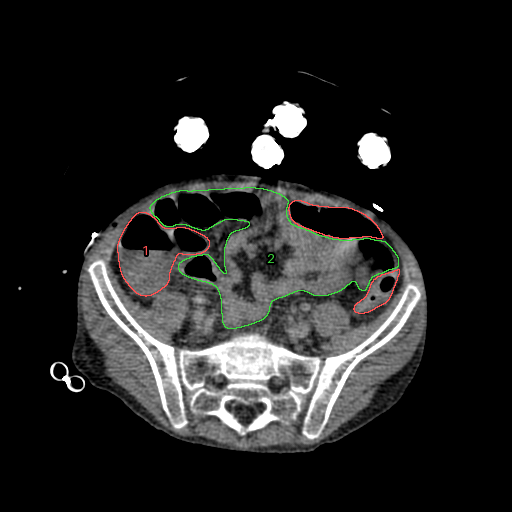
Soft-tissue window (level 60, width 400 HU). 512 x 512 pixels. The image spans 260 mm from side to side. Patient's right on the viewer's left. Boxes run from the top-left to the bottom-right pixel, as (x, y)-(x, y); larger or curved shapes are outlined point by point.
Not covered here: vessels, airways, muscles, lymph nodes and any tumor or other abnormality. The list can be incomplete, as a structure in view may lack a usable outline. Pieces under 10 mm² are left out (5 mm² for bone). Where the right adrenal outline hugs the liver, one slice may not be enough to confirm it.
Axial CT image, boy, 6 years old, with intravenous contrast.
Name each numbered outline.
1: large intestine
2: small intestine
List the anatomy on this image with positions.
- Large intestine: outline (138, 212) (150, 214) (165, 228) (189, 228) (209, 240) (208, 248) (201, 253) (179, 253) (171, 267) (167, 284) (146, 296) (136, 293) (123, 278) (117, 252) (117, 244) (124, 228); outline (294, 200) (301, 200) (319, 206) (348, 207) (357, 210) (369, 217) (377, 225) (383, 237) (338, 238) (305, 228) (295, 223) (290, 217) (288, 207); outline (397, 269) (399, 269) (399, 274) (389, 299) (385, 303) (368, 312) (355, 312) (353, 309) (354, 305) (366, 295) (373, 279) (381, 274) (391, 272)
- Small intestine: outline (244, 187) (263, 188) (281, 194) (288, 200) (286, 214) (290, 222) (316, 234) (340, 240) (370, 238) (385, 241) (397, 255) (398, 266) (373, 276) (365, 290) (359, 289) (354, 281) (328, 295) (298, 290) (273, 300) (263, 319) (241, 327) (225, 327) (217, 288) (182, 274) (178, 264) (191, 256) (208, 254) (225, 273) (226, 240) (231, 232) (249, 223) (225, 219) (205, 230) (185, 224) (165, 226) (149, 207) (161, 196) (179, 190)
- Skeleton: outline (97, 259) (104, 261) (105, 271) (113, 290) (137, 324) (154, 339) (173, 348) (183, 410) (187, 421) (183, 427) (177, 428) (168, 421) (149, 360) (136, 341) (114, 320) (102, 304) (89, 271) (90, 265); outline (249, 336) (256, 336) (267, 344) (305, 358) (317, 358) (319, 363) (311, 387) (299, 405) (260, 428) (248, 429) (267, 409) (263, 401) (247, 403) (237, 396) (226, 400) (223, 407) (242, 427) (238, 431) (217, 415) (198, 413) (191, 406) (193, 394) (180, 373) (180, 353) (184, 350) (199, 352); outline (409, 285) (415, 286) (420, 294) (403, 325) (389, 340) (362, 358) (352, 368) (331, 407) (319, 436) (314, 439) (305, 438) (302, 434) (304, 417) (310, 408) (326, 359) (347, 353) (369, 338) (391, 315)
- Outer skin contour: outline (220, 174) (244, 174) (253, 180) (285, 179) (329, 193) (388, 226) (407, 245) (419, 265) (425, 287) (427, 321) (417, 370) (404, 393) (389, 409) (340, 439) (294, 453) (236, 451) (187, 442) (150, 425) (111, 394) (78, 380) (72, 371) (78, 278) (84, 254) (94, 235) (137, 201) (157, 190) (189, 178)